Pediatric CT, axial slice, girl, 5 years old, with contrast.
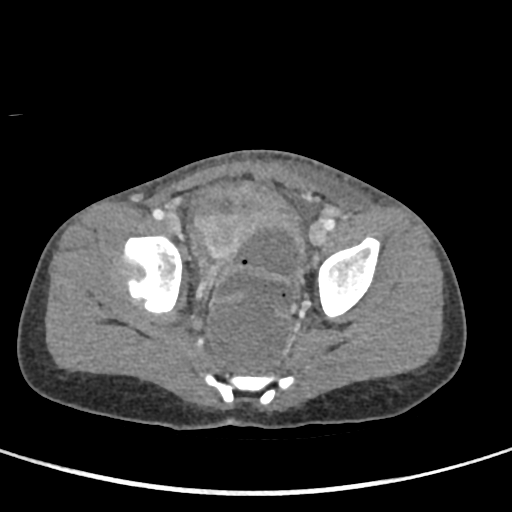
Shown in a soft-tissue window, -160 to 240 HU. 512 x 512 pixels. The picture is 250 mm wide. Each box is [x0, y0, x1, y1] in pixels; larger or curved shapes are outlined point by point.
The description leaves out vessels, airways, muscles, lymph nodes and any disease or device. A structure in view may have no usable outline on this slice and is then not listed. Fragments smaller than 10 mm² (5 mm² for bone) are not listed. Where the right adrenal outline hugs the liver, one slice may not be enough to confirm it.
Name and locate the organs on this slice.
| Structure | Location |
|---|---|
| Large intestine | outline 234,181 255,184 283,200 295,213 292,214 269,207 248,215 193,213 191,211 192,197 197,190 213,184; [194, 229, 207, 253]; outline 265,225 279,226 287,230 303,252 301,269 294,282 292,303 287,309 252,293 238,292 223,297 215,295 216,279 223,265 256,230; [304, 201, 315, 208]; about 18.2 cm² on this slice |
| Rectum | outline 231,294 257,296 277,305 289,317 290,334 286,349 280,359 266,371 256,374 230,371 220,364 213,353 207,330 208,318 213,302; about 13.0 cm² on this slice |
| Uterus and cervix | [193, 214, 244, 258]; about 3.8 cm² on this slice |
| Skeleton | outline 150,236 161,236 167,239 177,250 181,261 181,278 177,297 173,306 162,312 148,310 145,301 141,297 134,297 129,287 132,280 139,281 146,273 141,265 126,256 126,244 131,238; [207, 377, 232, 401]; [232, 376, 269, 389]; [261, 391, 273, 403]; [280, 378, 291, 387]; outline 367,238 372,238 379,244 371,281 361,297 352,306 338,315 330,316 325,312 320,300 318,284 320,268 333,254 356,246 |
| Outer skin contour | outline 250,149 291,152 327,164 398,200 428,226 452,266 465,313 465,348 450,379 421,403 393,417 286,430 235,427 174,430 80,411 56,403 34,390 20,369 17,332 34,270 55,231 80,210 110,195 197,160 |